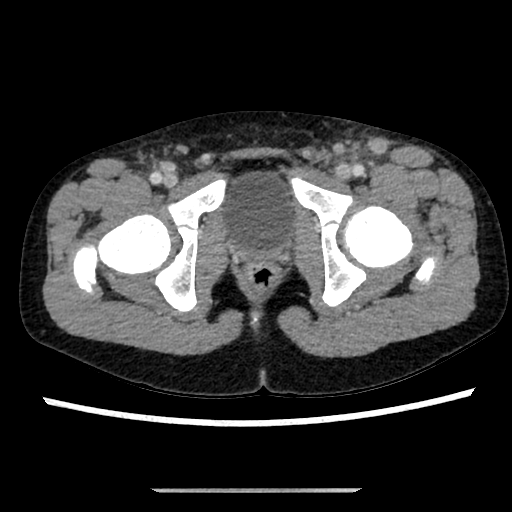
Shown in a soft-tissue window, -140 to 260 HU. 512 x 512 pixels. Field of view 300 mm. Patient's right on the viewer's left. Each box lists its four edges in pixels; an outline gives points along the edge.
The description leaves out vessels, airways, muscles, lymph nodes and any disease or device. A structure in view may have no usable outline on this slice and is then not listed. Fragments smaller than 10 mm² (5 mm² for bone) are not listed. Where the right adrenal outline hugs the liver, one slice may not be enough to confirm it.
Axial CT image, boy aged 9, IV contrast given.
Outlined structures:
Urinary bladder at outline (251, 171) (275, 172) (284, 179) (289, 188) (293, 204) (293, 229) (287, 243) (274, 250) (247, 249) (234, 240) (226, 228) (224, 201) (228, 186) (235, 177); 16.5 cm². Rectum: left=241, top=258, right=282, bottom=295; 3.9 cm². Right proximal femur: outline (141, 214) (155, 216) (166, 227) (170, 249) (165, 260) (153, 269) (132, 274) (118, 271) (99, 258) (94, 270) (93, 290) (86, 292) (79, 288) (73, 272) (76, 252) (89, 244) (97, 246) (108, 231) (128, 218); 14.7 cm². The left proximal femur is at outline (369, 205) (381, 206) (391, 211) (406, 226) (412, 237) (412, 248) (409, 253) (399, 261) (384, 267) (367, 266) (357, 262) (348, 253) (343, 241) (343, 230) (349, 218) (360, 208); left=416, top=257, right=436, bottom=280; 12.6 cm². The other bones are at outline (219, 179) (225, 182) (221, 203) (211, 211) (202, 212) (197, 219) (198, 237) (194, 269) (196, 303) (191, 309) (180, 311) (166, 300) (155, 283) (156, 276) (175, 259) (183, 245) (178, 231) (179, 227) (168, 207); outline (296, 177) (323, 189) (350, 196) (352, 199) (338, 224) (335, 239) (338, 249) (346, 259) (363, 270) (366, 277) (346, 299) (335, 306) (328, 305) (322, 299) (325, 273) (320, 220) (312, 209) (304, 207) (295, 196) (291, 181). Skin surface: outline (241, 110) (282, 110) (344, 118) (420, 138) (460, 159) (482, 183) (493, 204) (510, 264) (510, 298) (493, 330) (468, 348) (411, 377) (376, 389) (335, 397) (299, 397) (266, 392) (231, 399) (171, 395) (109, 377) (36, 342) (25, 328) (20, 314) (20, 261) (30, 214) (52, 177) (74, 160) (100, 148) (183, 120).